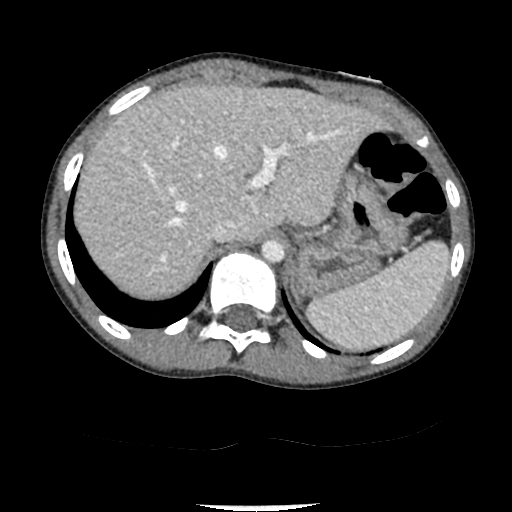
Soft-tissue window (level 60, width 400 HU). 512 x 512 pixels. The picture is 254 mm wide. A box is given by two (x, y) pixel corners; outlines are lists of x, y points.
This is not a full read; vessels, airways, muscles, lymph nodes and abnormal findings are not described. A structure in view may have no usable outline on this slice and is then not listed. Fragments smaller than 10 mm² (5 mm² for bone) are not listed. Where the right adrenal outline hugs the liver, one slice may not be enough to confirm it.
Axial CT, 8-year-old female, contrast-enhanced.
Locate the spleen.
Outline (430, 240) (440, 240) (447, 246) (447, 270) (432, 306) (406, 333) (378, 346) (351, 349) (331, 342) (311, 325) (306, 316) (311, 300) (381, 272).
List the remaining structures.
Spinal canal: (225, 303)-(256, 332)
Right lung: outline (69, 217) (92, 264) (118, 292) (138, 302) (165, 302) (181, 296) (198, 282) (205, 270) (208, 270) (207, 282) (199, 300) (188, 313) (160, 327) (139, 327) (115, 319) (97, 305) (74, 268) (66, 242) (66, 221)
Left lung: (296, 322)-(311, 338)
Liver: outline (208, 85) (305, 90) (363, 108) (385, 120) (392, 129) (370, 131) (361, 139) (343, 168) (331, 211) (321, 222) (303, 225) (284, 221) (242, 241) (214, 242) (191, 278) (178, 290) (156, 298) (132, 295) (118, 287) (99, 267) (74, 223) (73, 208) (82, 167) (101, 133) (130, 107) (167, 90)
Stomach: outline (347, 169) (371, 185) (385, 211) (407, 228) (409, 239) (398, 253) (381, 257) (383, 269) (346, 285) (305, 297) (297, 282) (298, 247) (293, 232) (298, 228) (320, 226) (330, 219)
Large intestine: outline (376, 131) (388, 132) (407, 140) (425, 156) (447, 198) (448, 209) (443, 215) (425, 215) (411, 225) (406, 224) (388, 212) (373, 184) (351, 166) (363, 139)
Left adrenal gland: (289, 259)-(303, 306)
Bones: outline (60, 240) (63, 240) (65, 242) (67, 252) (71, 261) (74, 273) (73, 283) (71, 283) (67, 279) (59, 262) (57, 247) (58, 242); outline (80, 153) (82, 155) (82, 162) (79, 167) (79, 171) (71, 187) (67, 190) (64, 188) (63, 181) (65, 169) (69, 161) (76, 154); (99, 316)-(130, 339); outline (144, 86) (147, 86) (149, 90) (143, 97) (120, 112) (113, 114) (110, 113) (110, 108) (122, 96) (132, 90); (165, 318)-(187, 334); outline (213, 322) (215, 322) (217, 325) (227, 326) (238, 333) (243, 333) (253, 329) (261, 332) (266, 332) (269, 336) (269, 341) (265, 343) (252, 341) (239, 352) (227, 339) (213, 338) (210, 336) (206, 337) (200, 335) (203, 329) (207, 328); outline (234, 253) (243, 253) (258, 259) (271, 270) (275, 282) (275, 302) (269, 311) (264, 311) (250, 303) (240, 302) (231, 303) (214, 312) (211, 302) (214, 270) (222, 258); (302, 340)-(325, 358); outline (406, 340) (412, 340) (412, 344) (409, 348) (397, 357) (381, 363) (372, 362) (372, 360) (375, 357); (418, 138)-(426, 145); (445, 180)-(459, 206); (450, 243)-(464, 276)
Skin surface: outline (208, 52) (240, 53) (372, 78) (400, 94) (429, 123) (467, 188) (475, 240) (471, 268) (457, 306) (438, 339) (418, 359) (373, 379) (322, 389) (277, 387) (225, 375) (168, 377) (140, 369) (111, 353) (66, 308) (46, 270) (41, 244) (44, 197) (60, 150) (81, 121) (128, 82) (169, 62)